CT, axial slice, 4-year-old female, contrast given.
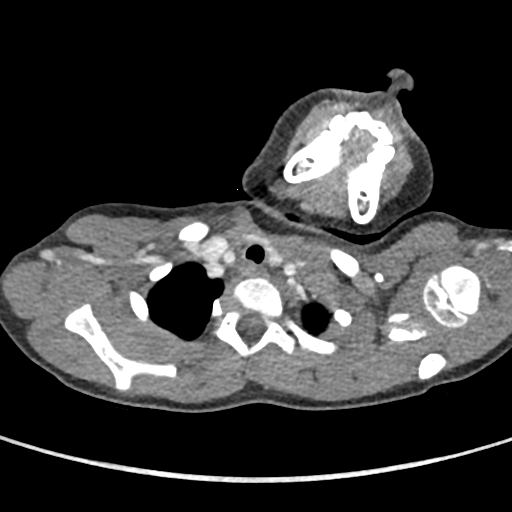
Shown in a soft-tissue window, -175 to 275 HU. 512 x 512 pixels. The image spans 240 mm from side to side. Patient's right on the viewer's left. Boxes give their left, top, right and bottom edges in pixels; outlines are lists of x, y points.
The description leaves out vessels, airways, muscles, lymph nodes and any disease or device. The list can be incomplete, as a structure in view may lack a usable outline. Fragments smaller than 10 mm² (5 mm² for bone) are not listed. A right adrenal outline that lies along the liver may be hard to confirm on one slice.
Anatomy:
Vertebral canal: left=240, top=316, right=262, bottom=339
Right lung: outline (190, 263) (200, 266) (209, 280) (219, 281) (222, 289) (211, 302) (211, 310) (200, 333) (188, 338) (163, 327) (152, 318) (148, 297) (156, 285) (174, 269)
Left lung: left=304, top=306, right=326, bottom=331
Esophagus: left=239, top=264, right=270, bottom=276
Bone: outline (84, 305) (90, 307) (91, 313) (101, 330) (112, 347) (122, 357) (146, 364) (171, 365) (175, 369) (174, 375) (137, 373) (131, 378) (128, 387) (120, 389) (116, 385) (112, 371) (89, 342) (83, 336) (66, 326) (68, 316); left=130, top=293, right=147, bottom=319; left=150, top=264, right=171, bottom=280; left=180, top=223, right=207, bottom=248; left=213, top=302, right=221, bottom=315; outline (230, 312) (235, 312) (238, 315) (235, 329) (239, 337) (247, 347) (251, 348) (254, 346) (267, 330) (268, 324) (270, 322) (273, 322) (277, 324) (293, 340) (293, 348) (291, 351) (286, 351) (278, 344) (271, 341) (256, 351) (244, 355) (241, 354) (233, 346) (217, 335) (217, 330) (222, 320); left=235, top=278, right=281, bottom=316; outline (351, 112) (366, 112) (373, 119) (382, 122) (392, 136) (393, 156) (383, 170) (377, 206) (373, 216) (364, 223) (357, 222) (350, 212) (347, 178) (349, 171) (366, 159) (376, 141) (367, 130) (356, 126) (350, 130) (347, 138) (340, 144) (339, 163) (323, 175) (297, 183) (288, 181) (284, 176) (284, 169) (291, 157) (315, 138) (326, 122) (337, 115); outline (291, 323) (307, 334) (320, 340) (331, 343) (334, 347) (333, 350) (329, 353) (319, 353) (302, 346) (289, 326); left=331, top=250, right=357, bottom=275; left=335, top=310, right=351, bottom=325; left=389, top=328, right=423, bottom=341; left=391, top=314, right=405, bottom=322; left=419, top=354, right=445, bottom=378; outline (452, 266) (459, 266) (469, 270) (477, 277) (479, 282) (476, 309) (466, 317) (463, 323) (456, 326) (446, 325) (437, 320) (424, 301) (424, 290) (428, 281) (433, 277) (439, 278) (446, 269)
Body surface (skin): outline (397, 80) (401, 83) (400, 97) (405, 115) (431, 160) (432, 204) (438, 210) (472, 224) (510, 228) (510, 353) (469, 377) (380, 405) (317, 411) (251, 404) (187, 413) (121, 406) (76, 391) (41, 368) (1, 332) (1, 266) (75, 213) (103, 203) (180, 206) (228, 200) (239, 192) (248, 166) (278, 118) (292, 103) (321, 89) (374, 90)